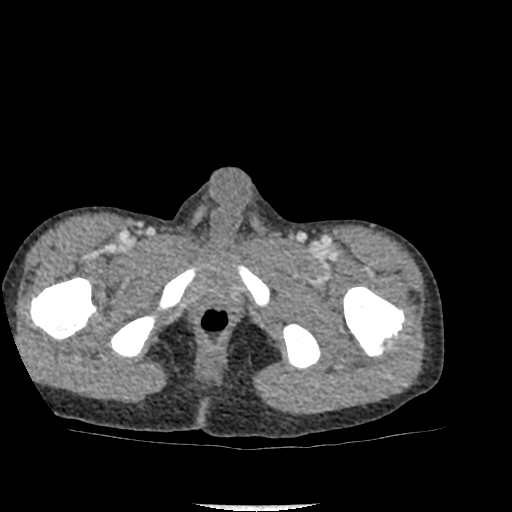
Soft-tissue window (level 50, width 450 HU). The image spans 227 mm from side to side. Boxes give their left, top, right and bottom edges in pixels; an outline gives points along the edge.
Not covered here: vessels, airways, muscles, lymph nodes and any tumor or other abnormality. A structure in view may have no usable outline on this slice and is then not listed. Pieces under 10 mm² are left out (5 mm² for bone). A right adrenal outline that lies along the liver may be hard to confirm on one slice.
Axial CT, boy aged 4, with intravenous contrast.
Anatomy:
- Rectum: outline (207, 306) (221, 306) (226, 308) (231, 317) (229, 327) (227, 329) (221, 345) (216, 350) (211, 350) (207, 346) (199, 326) (199, 314) (201, 310)
- Prostate: outline (215, 279) (225, 280) (232, 285) (233, 296) (227, 303) (212, 303) (206, 299) (204, 295) (204, 286) (209, 281)
- Right proximal femur: outline (74, 278) (84, 278) (89, 282) (91, 287) (90, 300) (95, 309) (88, 316) (85, 325) (66, 337) (54, 337) (33, 320) (30, 306) (34, 298) (47, 287)
- Left proximal femur: outline (356, 287) (367, 289) (401, 311) (403, 315) (400, 329) (396, 334) (392, 333) (391, 336) (384, 338) (382, 353) (377, 356) (367, 354) (346, 322) (344, 298) (351, 289)
- Other bones: outline (146, 316) (153, 317) (154, 322) (153, 327) (144, 341) (140, 351) (136, 355) (132, 356) (123, 356) (115, 351) (111, 346) (111, 340) (113, 336) (125, 325) (138, 318); outline (189, 269) (193, 269) (194, 275) (185, 287) (179, 301) (174, 305) (162, 308) (160, 306) (160, 301) (165, 286) (181, 273); outline (240, 266) (243, 266) (249, 270) (260, 279) (267, 287) (269, 291) (269, 298) (265, 304) (260, 305) (255, 301) (251, 292) (242, 280) (239, 273); outline (290, 324) (296, 324) (307, 330) (316, 341) (320, 354) (315, 363) (304, 368) (299, 368) (290, 363) (287, 356) (285, 340) (283, 337) (283, 329)
- Outer skin contour: outline (227, 168) (244, 173) (265, 199) (288, 218) (307, 222) (370, 222) (397, 233) (417, 249) (435, 279) (443, 318) (443, 362) (439, 376) (430, 388) (368, 423) (282, 440) (223, 438) (194, 432) (148, 433) (99, 427) (69, 419) (48, 403) (24, 363) (1, 302) (1, 276) (24, 240) (47, 219) (75, 208) (103, 206) (153, 216) (170, 214) (214, 173)